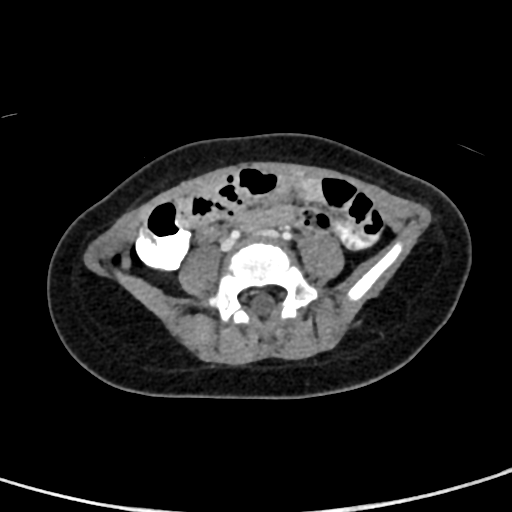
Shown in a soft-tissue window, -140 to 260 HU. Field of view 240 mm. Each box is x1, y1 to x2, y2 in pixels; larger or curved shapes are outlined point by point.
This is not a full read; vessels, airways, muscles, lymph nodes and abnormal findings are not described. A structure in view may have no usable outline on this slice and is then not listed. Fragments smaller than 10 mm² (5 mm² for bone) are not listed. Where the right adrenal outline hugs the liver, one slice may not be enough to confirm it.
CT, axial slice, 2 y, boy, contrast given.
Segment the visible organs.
[{"structure": "large intestine", "location": ["outline [166, 200, 173, 200, 176, 203, 179, 224, 191, 232, 189, 249, 181, 264, 174, 271, 163, 271, 148, 266, 139, 258, 135, 249, 136, 236, 144, 218, 153, 206]", "outline [326, 175, 351, 181, 376, 203, 385, 220, 385, 228, 375, 243, 363, 249, 351, 250, 333, 233, 304, 232, 296, 227, 301, 206, 325, 204, 320, 179]"]},
{"structure": "small intestine", "location": ["outline [241, 167, 316, 175, 323, 203, 299, 205, 295, 218, 288, 224, 250, 232, 235, 228, 219, 241, 193, 247, 193, 233, 180, 223, 175, 198]"]},
{"structure": "skeleton", "location": ["outline [257, 244, 279, 248, 316, 295, 300, 306, 292, 317, 285, 317, 282, 309, 287, 291, 283, 286, 275, 283, 251, 285, 237, 294, 239, 306, 247, 319, 242, 322, 237, 322, 232, 317, 224, 319, 211, 301, 218, 294, 222, 279, 231, 273, 230, 265, 233, 256, 243, 248]", "outline [396, 245, 400, 247, 400, 251, 394, 260, 377, 277, 360, 297, 356, 299, 350, 297, 349, 292, 354, 285]"]},
{"structure": "outer skin contour", "location": ["outline [272, 132, 297, 132, 334, 140, 432, 184, 455, 205, 469, 232, 471, 266, 461, 296, 445, 324, 396, 371, 362, 387, 317, 397, 154, 397, 119, 389, 87, 371, 68, 352, 58, 336, 46, 293, 52, 256, 68, 227, 123, 180, 165, 152, 210, 138]"]}]